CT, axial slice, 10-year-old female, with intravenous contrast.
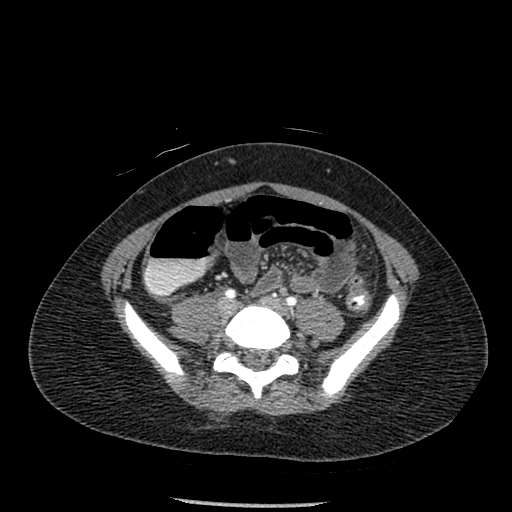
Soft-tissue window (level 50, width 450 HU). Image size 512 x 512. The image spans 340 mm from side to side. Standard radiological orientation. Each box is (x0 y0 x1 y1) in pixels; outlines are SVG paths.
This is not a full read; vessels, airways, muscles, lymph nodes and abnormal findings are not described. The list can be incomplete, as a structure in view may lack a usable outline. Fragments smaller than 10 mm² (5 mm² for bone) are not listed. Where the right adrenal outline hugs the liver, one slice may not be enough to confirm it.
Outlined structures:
| Organ or tissue | Where |
|---|---|
| Small intestine | outline M258 193L310 202L350 215L354 223L356 265L340 289L332 293L292 291L290 278L311 273L318 263L304 246L288 242L277 243L260 255L251 285L238 282L225 253L226 218L232 203Z; outline M274 264L278 266L283 273L282 284L279 287L266 293L251 296L249 294L251 289L268 269Z; 42.7 cm² |
| Large intestine | outline M194 204L218 206L224 212L218 256L201 277L167 296L152 297L142 282V263L148 243L166 218L178 209Z; (346 277 370 313); 27.6 cm² |
| Bones | outline M127 303L145 326L169 350L175 354L177 362L182 371L180 374L165 369L134 337L126 323L125 307Z; outline M223 353L234 356L240 365L252 371L267 370L275 364L279 357L283 354H287L296 359L298 365L297 371L292 374L283 373L264 385L261 388L260 396L257 398L254 396L251 386L246 381L240 379L236 374L230 371H218L214 369V362L217 356Z; (225 305 289 350); outline M391 296L396 299L398 305L397 321L365 355L351 372L342 387L336 392L329 394L322 385L332 364L375 323Z |
| Skin surface | outline M248 142L309 146L362 166L410 208L459 268L483 320L487 360L464 403L436 432L401 449L350 461L314 463L271 457L208 455L165 449L100 433L59 411L38 389L28 360L32 321L44 293L74 250L132 193L164 170L204 152Z |